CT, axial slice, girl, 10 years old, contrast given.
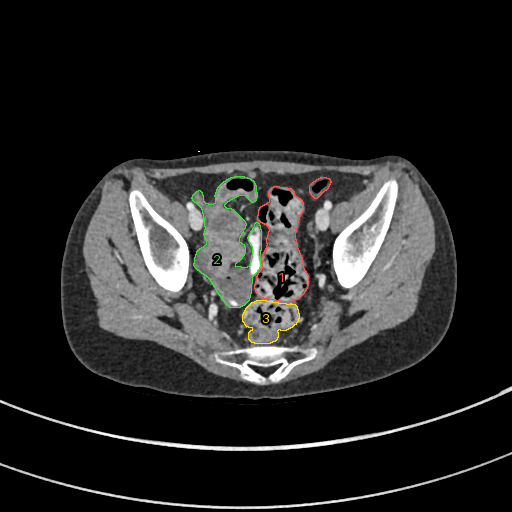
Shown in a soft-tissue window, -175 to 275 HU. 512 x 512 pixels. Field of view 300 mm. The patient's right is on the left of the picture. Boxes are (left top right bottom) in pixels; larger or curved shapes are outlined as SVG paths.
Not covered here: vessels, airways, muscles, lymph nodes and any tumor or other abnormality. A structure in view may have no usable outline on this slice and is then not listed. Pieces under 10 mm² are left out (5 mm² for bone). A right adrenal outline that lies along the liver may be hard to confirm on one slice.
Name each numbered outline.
1: large intestine
2: small intestine
3: rectum
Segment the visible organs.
Small intestine: outline M234 176L253 180L257 192L253 202L239 195L224 205L233 209L246 223L239 238L245 246V253L236 266L246 267L250 264L252 247L247 237L255 222L259 223L261 229L260 267L252 277L249 300L240 307H229L210 280L193 265L196 251L206 240L203 235L205 227L202 210L191 197L200 190L203 200L212 204L215 202L217 187Z; 19.5 cm²
Large intestine: outline M273 186L291 188L303 202L295 238L303 267L308 275V285L300 297L291 301L260 297L254 288L256 276L262 267L261 257L267 244L269 230L257 219L258 209L269 201L268 191Z; (309 177 331 198); 16.5 cm²
Rectum: (242 300 299 343); 6.4 cm²
Bones: outline M134 190L142 194L154 211L169 223L186 243L189 254L187 276L182 287L175 292L162 287L150 273L144 261L129 204L130 193Z; outline M295 346L314 349L316 352L314 357L295 365L285 376L276 381H273L270 376L283 364L282 362L267 365L248 363L246 365L250 369L264 378L263 381L257 382L244 378L237 367L224 365L216 361L217 352L219 350L234 351L254 347L292 348Z; outline M392 180L397 185V195L384 239L363 277L351 287H344L339 282L333 265L334 243L337 237L369 207L383 185Z
Skin surface: outline M232 150H291L358 161L396 156L417 169L441 203L453 237L457 262L453 314L442 339L426 357L394 375L328 393L288 399H212L173 395L117 383L91 371L74 354L62 321L60 272L70 228L94 187L113 168L129 160L149 158L165 161Z